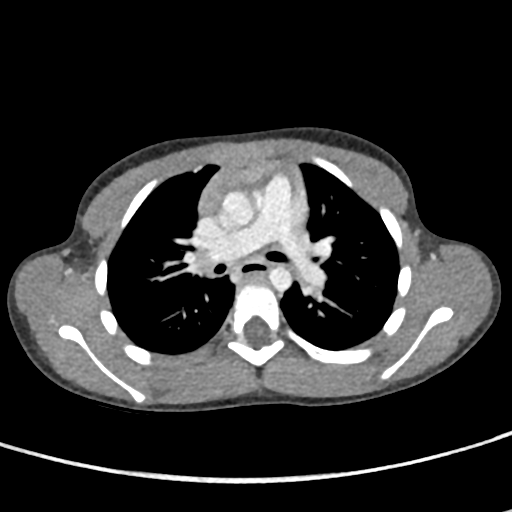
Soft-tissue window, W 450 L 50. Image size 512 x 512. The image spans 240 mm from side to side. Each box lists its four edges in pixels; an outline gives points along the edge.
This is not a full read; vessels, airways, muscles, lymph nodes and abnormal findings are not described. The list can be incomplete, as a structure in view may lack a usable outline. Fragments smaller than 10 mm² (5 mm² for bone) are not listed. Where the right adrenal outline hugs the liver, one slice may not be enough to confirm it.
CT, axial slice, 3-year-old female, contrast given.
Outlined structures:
The right lung is at outline (206, 166) (216, 169) (199, 194) (195, 224) (187, 237) (173, 240) (186, 248) (180, 259) (164, 264) (184, 266) (158, 279) (184, 273) (200, 279) (226, 277) (233, 286) (233, 299) (219, 328) (199, 346) (179, 353) (153, 351) (133, 341) (119, 324) (108, 292) (108, 262) (131, 219) (154, 190) (170, 178) (188, 172) (195, 174). The heart is at outline (279, 173) (284, 173) (291, 187) (305, 197) (307, 243) (301, 259) (294, 260) (277, 240) (231, 260) (215, 258) (194, 244) (193, 237) (199, 222) (220, 211) (225, 195) (262, 189). Thymus: outline (264, 158) (284, 159) (293, 162) (300, 172) (305, 192) (295, 189) (285, 172) (278, 172) (272, 175) (266, 184) (259, 189) (226, 193) (221, 198) (216, 214) (203, 218) (199, 217) (199, 204) (204, 189) (221, 168) (239, 167). Esophagus at left=240, top=261, right=268, bottom=274. Left lung at outline (307, 163) (336, 177) (374, 208) (398, 252) (397, 289) (389, 316) (374, 336) (346, 349) (325, 349) (304, 339) (290, 327) (280, 307) (284, 292) (294, 283) (304, 294) (320, 296) (326, 280) (322, 265) (332, 251) (327, 238) (311, 239) (306, 226) (309, 206) (301, 167). Bone at outline (63, 325) (72, 326) (78, 330) (89, 350) (102, 365) (118, 379) (141, 393) (144, 396) (144, 398) (139, 402) (137, 401) (125, 388) (103, 372) (86, 350) (76, 341) (63, 338) (58, 332) (58, 330); left=95, top=260, right=106, bottom=294; left=100, top=310, right=116, bottom=334; outline (154, 180) (156, 182) (153, 187) (137, 207) (128, 221) (122, 226) (122, 220) (124, 215) (134, 197) (148, 183); left=124, top=345, right=149, bottom=364; outline (278, 340) (280, 340) (283, 343) (283, 346) (271, 357) (259, 365) (248, 361) (228, 346) (230, 342) (235, 343) (238, 341) (240, 343) (247, 344) (250, 348) (254, 350) (259, 350) (264, 346) (269, 346); left=233, top=285, right=278, bottom=333; outline (289, 332) (292, 332) (296, 336) (323, 350) (369, 350) (369, 355) (364, 360) (356, 363) (339, 364) (323, 362) (312, 357) (289, 335); outline (315, 158) (325, 160) (336, 166) (348, 178) (351, 182) (351, 185) (348, 185) (333, 173) (318, 164) (314, 160); left=380, top=208, right=402, bottom=246; outline (441, 307) (450, 308) (453, 313) (451, 317) (445, 321) (437, 323) (432, 326) (425, 333) (415, 349) (404, 362) (388, 377) (383, 378) (381, 376) (382, 374) (397, 362) (410, 349) (424, 328) (430, 316) (435, 310); left=384, top=308, right=405, bottom=335; left=398, top=266, right=411, bottom=295. Body surface (skin) at outline (286, 127) (339, 130) (380, 147) (403, 168) (419, 214) (427, 226) (442, 236) (473, 246) (489, 259) (499, 280) (499, 305) (487, 330) (465, 354) (416, 385) (370, 401) (325, 406) (265, 404) (167, 414) (133, 413) (92, 403) (65, 390) (38, 369) (22, 347) (10, 320) (6, 303) (8, 286) (14, 272) (27, 257) (66, 236) (86, 190) (102, 172) (142, 148) (167, 140).